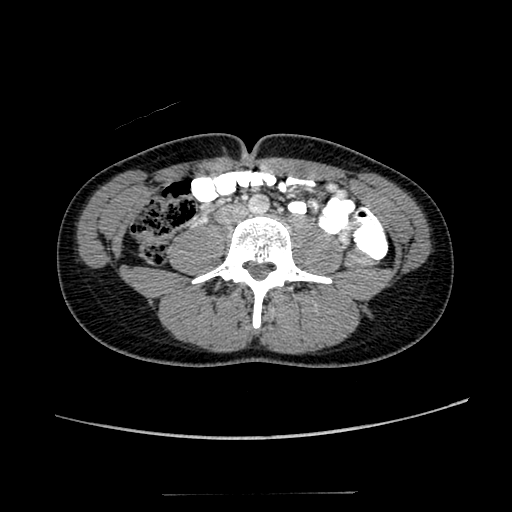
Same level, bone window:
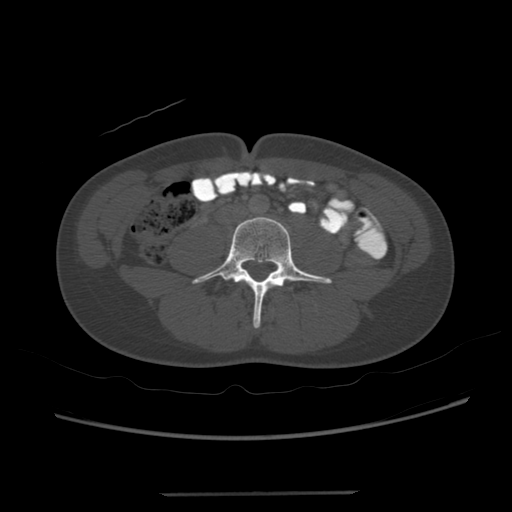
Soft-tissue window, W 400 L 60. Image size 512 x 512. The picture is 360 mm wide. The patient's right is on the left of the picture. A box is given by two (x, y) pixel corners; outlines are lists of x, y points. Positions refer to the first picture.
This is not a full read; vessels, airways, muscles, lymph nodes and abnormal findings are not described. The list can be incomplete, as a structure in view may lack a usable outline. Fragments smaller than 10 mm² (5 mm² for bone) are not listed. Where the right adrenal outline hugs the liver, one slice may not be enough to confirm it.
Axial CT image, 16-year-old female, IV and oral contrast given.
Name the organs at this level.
Small intestine and large intestine.
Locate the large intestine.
Outline (184, 178) (191, 178) (190, 191) (197, 201) (197, 212) (195, 217) (174, 236) (167, 248) (166, 258) (161, 263) (153, 265) (141, 255) (129, 228) (130, 221) (143, 202) (155, 191) (170, 182); (344, 245)-(375, 268).
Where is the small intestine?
Outline (234, 171) (262, 171) (277, 176) (295, 176) (312, 180) (316, 185) (294, 186) (285, 191) (278, 190) (271, 186) (254, 190) (248, 188) (246, 191) (242, 191) (238, 187) (235, 192) (229, 195) (208, 201) (202, 201) (196, 197) (193, 190) (194, 179) (201, 176) (212, 178) (226, 172); (287, 199)-(318, 214); outline (329, 181) (338, 184) (356, 196) (361, 204) (379, 221) (385, 231) (387, 242) (387, 249) (382, 258) (377, 258) (352, 241) (344, 245) (334, 234) (318, 226) (318, 218) (329, 198) (324, 188).
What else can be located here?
Bones: outline (260, 215) (277, 219) (284, 227) (288, 227) (292, 259) (298, 268) (324, 276) (331, 282) (287, 279) (281, 286) (270, 287) (261, 303) (260, 324) (255, 328) (252, 322) (254, 293) (248, 284) (242, 281) (235, 282) (231, 278) (224, 279) (220, 275) (198, 283) (192, 281) (224, 262) (231, 236) (240, 222) with a hole (247, 260) (270, 261) (277, 267) (258, 281) (242, 267)
Skin surface: outline (209, 133) (230, 134) (248, 144) (272, 134) (321, 138) (368, 156) (422, 188) (445, 221) (453, 253) (451, 291) (433, 327) (398, 353) (347, 367) (302, 367) (261, 361) (210, 367) (168, 365) (119, 353) (87, 333) (64, 300) (56, 265) (60, 225) (71, 200) (93, 176) (120, 160) (171, 140)